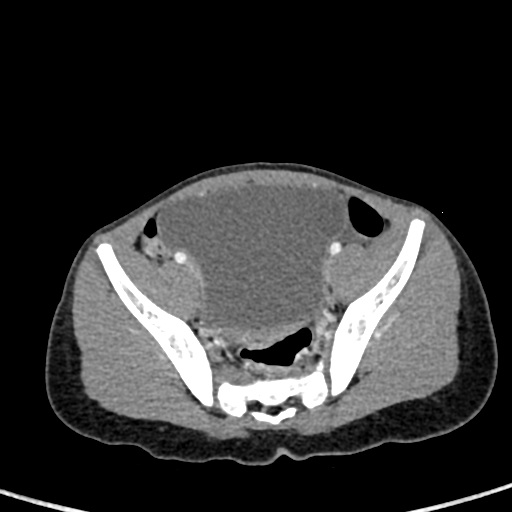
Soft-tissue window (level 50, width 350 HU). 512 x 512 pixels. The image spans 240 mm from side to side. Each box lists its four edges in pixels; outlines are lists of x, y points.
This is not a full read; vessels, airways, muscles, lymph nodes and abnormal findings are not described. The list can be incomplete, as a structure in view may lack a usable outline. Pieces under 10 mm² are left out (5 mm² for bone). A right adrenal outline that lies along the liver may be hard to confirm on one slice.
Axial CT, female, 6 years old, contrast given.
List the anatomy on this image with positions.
Large intestine: outline (154, 215) (157, 216) (156, 226) (161, 241) (173, 251) (172, 256) (168, 259) (154, 259) (146, 254) (140, 247) (140, 235) (142, 228) (147, 220); outline (304, 324) (310, 325) (316, 336) (314, 360) (307, 370) (289, 375) (269, 376) (246, 369) (238, 360) (236, 355) (238, 348) (267, 344); outline (345, 192) (351, 192) (360, 196) (383, 215) (386, 225) (382, 235) (367, 240) (348, 240) (344, 237) (348, 224) (347, 208) (344, 196)
Urinary bladder: outline (259, 181) (313, 184) (337, 190) (345, 208) (344, 229) (327, 247) (324, 297) (315, 315) (292, 325) (268, 330) (220, 327) (208, 322) (204, 316) (200, 275) (194, 258) (163, 241) (158, 217) (163, 207) (176, 198)
Uterus and cervix: outline (291, 326) (294, 327) (265, 343) (257, 345) (241, 344) (239, 343) (237, 338) (239, 332) (267, 332)
Bones: outline (103, 243) (111, 246) (121, 268) (137, 289) (159, 308) (183, 321) (195, 336) (205, 352) (211, 371) (211, 405) (204, 404) (191, 391) (156, 339) (122, 301) (96, 250); outline (320, 363) (322, 365) (320, 371) (323, 375) (327, 392) (322, 402) (311, 408) (305, 405) (300, 392) (289, 395) (284, 400) (274, 404) (265, 404) (257, 399) (247, 398) (244, 400) (245, 411) (240, 416) (232, 415) (220, 404) (218, 391) (225, 382) (233, 386) (248, 386) (258, 381) (299, 380) (316, 371); left=252, top=408, right=295, bottom=424; outline (415, 219) (421, 220) (424, 226) (409, 277) (376, 324) (347, 385) (334, 395) (331, 391) (330, 365) (335, 332) (348, 306) (374, 287) (393, 265) (406, 240) (410, 224)
Skin surface: outline (247, 162) (290, 162) (328, 170) (372, 190) (418, 204) (450, 230) (479, 276) (487, 297) (497, 346) (495, 381) (489, 397) (476, 415) (459, 428) (425, 441) (385, 445) (354, 455) (251, 466) (221, 461) (184, 463) (159, 459) (132, 447) (109, 445) (87, 438) (57, 416) (46, 392) (46, 347) (64, 281) (81, 246) (97, 230) (174, 184) (205, 170)